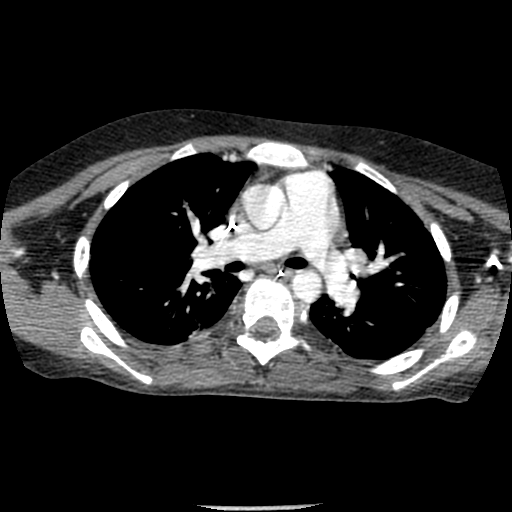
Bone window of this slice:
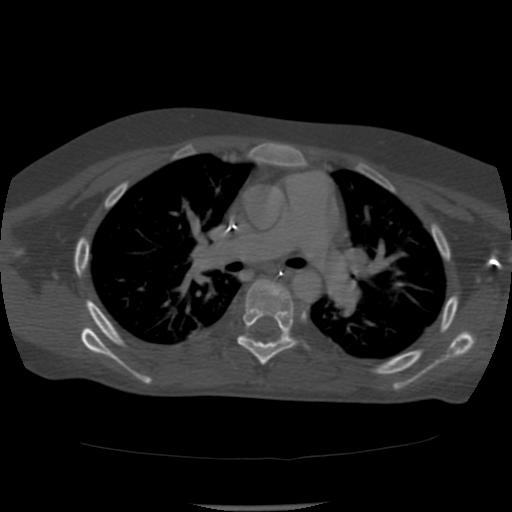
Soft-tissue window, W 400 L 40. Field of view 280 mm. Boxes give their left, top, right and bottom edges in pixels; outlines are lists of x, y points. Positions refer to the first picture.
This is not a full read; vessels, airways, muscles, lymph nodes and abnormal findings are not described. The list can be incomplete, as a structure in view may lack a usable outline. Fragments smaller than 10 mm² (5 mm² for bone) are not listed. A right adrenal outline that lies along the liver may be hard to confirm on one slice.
Axial CT image, 12 y, boy, with intravenous and oral contrast.
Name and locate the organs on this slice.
Right lung: outline (205, 153) (233, 164) (251, 162) (254, 167) (222, 221) (206, 231) (188, 202) (182, 201) (181, 207) (195, 244) (188, 258) (191, 264) (175, 289) (182, 298) (193, 281) (200, 285) (206, 283) (209, 285) (205, 294) (207, 300) (216, 292) (206, 273) (211, 270) (223, 272) (233, 262) (242, 265) (238, 271) (231, 272) (240, 286) (224, 313) (211, 325) (204, 327) (199, 323) (177, 343) (144, 341) (124, 329) (100, 300) (90, 273) (92, 240) (104, 217) (130, 187) (171, 162); 57.7 cm²
Heart: outline (294, 166) (317, 168) (333, 181) (343, 205) (341, 236) (329, 249) (308, 260) (249, 264) (239, 255) (230, 236) (228, 217) (232, 205) (254, 175) (273, 168); 28.2 cm²
Spinal canal: left=256, top=316, right=275, bottom=334
Esophagus: left=276, top=268, right=285, bottom=279
Left lung: outline (338, 168) (357, 172) (398, 197) (421, 221) (443, 261) (445, 299) (436, 319) (412, 344) (384, 359) (359, 358) (346, 353) (310, 319) (312, 304) (324, 295) (343, 316) (351, 315) (361, 295) (358, 282) (387, 269) (398, 257) (396, 254) (386, 255) (381, 241) (373, 258) (352, 244) (342, 198) (330, 174); 42.6 cm²
Bones: outline (81, 238) (84, 238) (87, 241) (89, 245) (89, 251) (86, 266) (81, 275) (78, 275) (74, 266) (74, 254) (76, 245); outline (85, 327) (90, 327) (105, 346) (128, 367) (135, 372) (150, 377) (151, 381) (149, 383) (142, 381) (113, 358) (102, 353) (95, 353) (88, 349) (83, 344) (80, 337) (81, 331); outline (88, 300) (93, 302) (108, 319) (122, 340) (124, 344) (123, 345) (113, 342) (96, 325) (85, 305); left=104, top=182, right=127, bottom=207; left=172, top=144, right=195, bottom=158; outline (259, 279) (267, 279) (281, 284) (289, 292) (294, 306) (293, 322) (289, 329) (289, 336) (297, 342) (293, 346) (278, 352) (263, 364) (249, 350) (237, 342) (240, 335) (264, 343) (274, 342) (282, 333) (277, 322) (270, 315) (264, 315) (246, 327) (243, 319) (246, 312) (246, 294) (251, 285); outline (269, 142) (275, 144) (288, 145) (295, 148) (301, 153) (306, 164) (284, 166) (266, 162) (259, 163) (248, 156) (248, 154) (253, 148) (260, 144); outline (360, 163) (365, 164) (381, 175) (394, 187) (395, 190) (391, 191) (387, 187) (385, 187) (365, 173) (359, 171) (356, 168); outline (415, 350) (421, 351) (420, 356) (415, 362) (405, 369) (390, 374) (380, 374) (374, 371) (375, 369) (392, 358) (406, 352); outline (463, 331) (471, 333) (475, 338) (473, 345) (468, 351) (461, 355) (441, 361) (402, 387) (399, 387) (397, 389) (394, 388) (393, 384) (395, 382) (402, 382) (411, 378) (433, 363) (434, 361) (444, 357) (452, 340); outline (433, 224) (435, 224) (438, 227) (447, 242) (450, 251) (449, 259) (446, 259) (442, 255) (432, 235) (431, 227); outline (452, 296) (457, 297) (457, 308) (449, 327) (442, 332) (440, 328) (442, 322) (443, 309) (446, 302)
Skin surface: outline (171, 108) (209, 109) (301, 122) (382, 128) (433, 142) (488, 165) (499, 180) (510, 211) (510, 301) (491, 355) (471, 392) (459, 401) (423, 399) (395, 403) (229, 395) (148, 395) (88, 379) (51, 378) (33, 371) (20, 354) (1, 301) (1, 211) (14, 179) (35, 161) (90, 130) (129, 115)